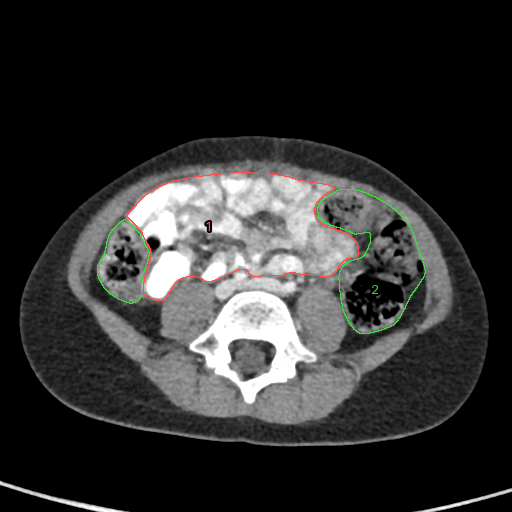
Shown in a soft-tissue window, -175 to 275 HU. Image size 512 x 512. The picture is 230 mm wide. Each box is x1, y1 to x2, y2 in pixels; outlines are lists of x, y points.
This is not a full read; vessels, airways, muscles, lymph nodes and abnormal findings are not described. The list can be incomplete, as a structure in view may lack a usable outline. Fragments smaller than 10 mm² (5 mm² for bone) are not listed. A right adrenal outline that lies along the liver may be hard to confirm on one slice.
CT, axial slice, 5-year-old girl, contrast given.
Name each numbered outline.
1: small intestine
2: large intestine
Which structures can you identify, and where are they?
- Large intestine: outline [123, 219, 127, 220, 140, 233, 149, 252, 141, 281, 141, 296, 132, 303, 110, 294, 103, 287, 97, 275, 97, 265, 104, 253, 108, 235]; outline [338, 189, 366, 192, 394, 208, 411, 227, 424, 265, 424, 276, 398, 320, 378, 331, 357, 332, 342, 309, 339, 271, 346, 262, 365, 253, 370, 234, 354, 234, 318, 217, 320, 201]
- Small intestine: outline [232, 172, 278, 174, 333, 186, 316, 203, 315, 217, 326, 226, 350, 235, 357, 242, 358, 254, 344, 260, 329, 276, 294, 272, 279, 276, 252, 276, 245, 269, 239, 269, 212, 281, 195, 276, 183, 277, 164, 299, 146, 297, 143, 282, 151, 253, 142, 233, 126, 216, 128, 212, 145, 194, 167, 182]
- Skeleton: outline [249, 291, 263, 291, 282, 301, 299, 342, 315, 356, 312, 361, 297, 360, 292, 377, 262, 387, 251, 403, 245, 401, 234, 381, 217, 374, 213, 367, 207, 365, 203, 353, 190, 348, 190, 344, 208, 330, 235, 295] with a hole [237, 338, 262, 339, 275, 346, 276, 353, 268, 372, 244, 382, 228, 367, 230, 354, 227, 345]
- Outer skin contour: outline [234, 135, 302, 138, 360, 154, 406, 183, 452, 230, 483, 291, 488, 316, 488, 344, 475, 386, 451, 416, 425, 431, 385, 441, 352, 445, 271, 446, 196, 439, 107, 423, 65, 405, 41, 383, 22, 344, 20, 303, 30, 272, 54, 232, 94, 192, 151, 156, 189, 140]